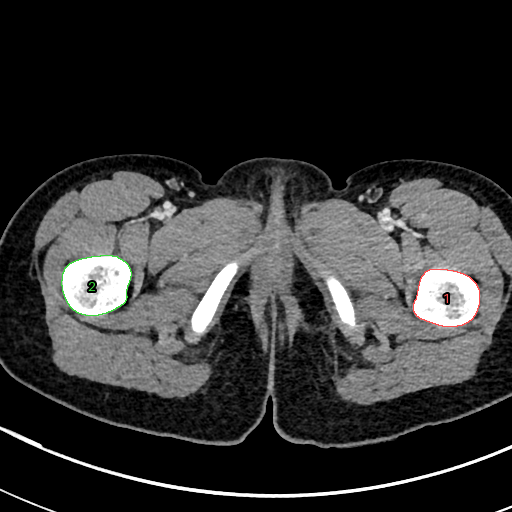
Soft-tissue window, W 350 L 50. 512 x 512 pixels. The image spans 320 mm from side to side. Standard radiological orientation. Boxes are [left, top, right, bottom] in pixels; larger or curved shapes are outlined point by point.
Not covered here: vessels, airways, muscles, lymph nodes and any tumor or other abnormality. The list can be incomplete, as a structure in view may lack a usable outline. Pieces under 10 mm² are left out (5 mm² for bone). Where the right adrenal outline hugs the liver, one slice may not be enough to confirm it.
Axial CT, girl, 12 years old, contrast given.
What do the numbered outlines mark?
1: left proximal femur
2: right proximal femur
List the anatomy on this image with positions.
- Right proximal femur: outline 100,255 117,256 128,264 131,276 126,290 126,300 106,313 98,315 78,313 69,306 64,297 61,285 62,273 64,268 75,260
- Left proximal femur: outline 429,269 457,271 469,276 476,283 479,289 479,305 471,320 462,325 442,326 416,316 413,311 413,303 419,281 424,272
- Other bones: outline 232,263 236,265 235,273 225,288 210,321 202,331 195,331 192,327 192,316 196,308 216,276 228,264; outline 331,278 336,280 342,286 351,303 354,317 354,324 352,326 342,320 336,308 336,304 328,285 328,281
- Skin surface: outline 116,154 153,154 174,158 208,179 219,177 236,164 261,157 304,161 336,182 342,182 372,164 396,159 444,162 487,177 511,196 510,401 466,419 426,427 390,441 327,449 292,442 268,422 230,445 201,445 148,435 98,423 24,388 0,366 1,229 23,202 54,174 84,160